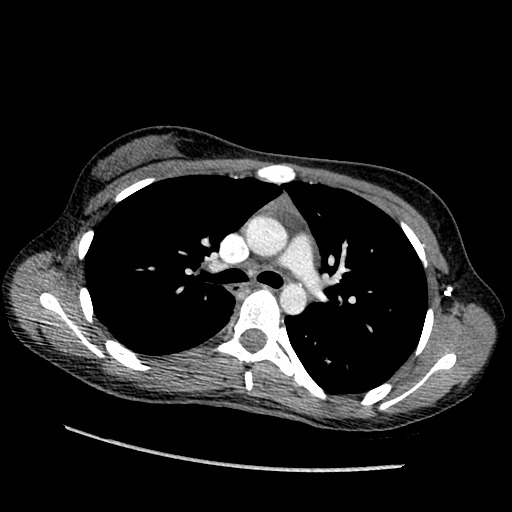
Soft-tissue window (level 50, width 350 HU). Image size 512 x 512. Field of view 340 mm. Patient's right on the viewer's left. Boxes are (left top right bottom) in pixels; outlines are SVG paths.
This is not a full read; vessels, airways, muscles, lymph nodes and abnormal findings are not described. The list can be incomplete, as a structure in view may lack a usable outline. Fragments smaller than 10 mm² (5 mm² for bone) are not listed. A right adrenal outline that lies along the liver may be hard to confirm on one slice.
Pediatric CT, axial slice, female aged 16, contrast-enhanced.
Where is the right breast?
Outline M162 125L199 130L239 146L240 151L233 157L157 160L125 171L95 193L86 194L76 189L75 183L87 163L107 144L128 132Z.
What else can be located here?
- Spinal canal: (240 329 265 351)
- Right lung: outline M190 175L227 176L235 180L254 178L279 186L281 193L228 233L217 249L205 255L200 262L199 268L211 274L231 268L239 271L234 281L224 286L235 302L223 327L201 343L181 351L160 355L139 353L120 342L96 316L86 283V254L95 229L117 204L155 182Z with a hole M203 238L208 239V247L201 243Z with a hole M187 267L195 272L187 275L184 271Z
- Left lung: outline M291 182L344 190L373 205L399 227L421 265L427 304L419 338L400 365L374 387L363 391L334 392L325 389L308 372L290 342L286 319L299 316L311 304L333 302L327 290L338 284L347 272L353 271L346 266L349 245L346 237L339 244L337 261L333 253L324 260L328 268H333L336 263L334 271L323 270L324 257L318 241L283 187Z with a hole M338 293L344 298L343 306L337 305L335 296Z with a hole M351 294L363 303L348 304L347 297Z with a hole M363 319L374 329L372 334L363 324Z with a hole M326 356L333 360L329 373L323 360Z
- Thymus: outline M284 192L286 193L301 217L296 213L280 208H266L258 211L263 206L276 199Z
- Esophagus: (227 282 254 293)
- Skeleton: outline M44 293L51 294L57 300L66 317L77 327L80 333L87 341L102 353V357L94 353L84 344L58 313L49 310L42 305L40 301V296Z; outline M89 231L93 233L91 241L86 252L81 258L78 254L79 243L84 234Z; (79 288 92 321); outline M109 340L116 342L131 352L142 365L147 366L148 368L144 370L134 369L118 361L108 351L106 347V342Z; outline M149 178L152 179L151 182L122 199L116 200L117 195L126 188L139 181Z; outline M260 290H267L275 299L279 310L278 327L285 329L293 351L305 371L323 392L325 396L323 398L314 395L300 385L292 374L287 375L271 360L247 362L218 349L234 337V327L240 318V309L245 299Z with a hole M252 327L261 329L267 336L265 345L254 354L246 351L237 340L244 330Z with a hole M277 340L288 353L287 356L275 342Z; (245 372 252 389); (258 165 293 182); outline M384 384H388L390 386V389L381 399L369 405H364L362 403L368 392Z; outline M447 353H452L456 357V360L451 367L447 369H439L432 372L418 387L406 396L384 409L380 408V406L384 402L392 400L402 395L415 386L423 379L437 361Z; outline M402 223L405 224L414 233L419 242L422 244L425 254V265L424 261L418 255V253L402 228Z; outline M429 310H431L433 314L432 328L423 349L417 354L416 351L422 334L426 314Z
- Outer skin contour: outline M162 125L193 128L262 152L382 166L403 172L430 188L453 216L471 264L495 294L502 309L495 344L470 393L449 409L400 429L381 433H349L225 407L118 399L85 385L31 351L16 336L10 324L1 296L2 275L14 257L59 216L80 172L102 147L133 130Z